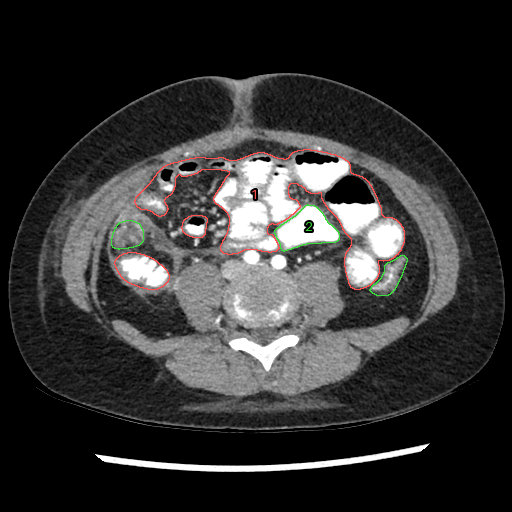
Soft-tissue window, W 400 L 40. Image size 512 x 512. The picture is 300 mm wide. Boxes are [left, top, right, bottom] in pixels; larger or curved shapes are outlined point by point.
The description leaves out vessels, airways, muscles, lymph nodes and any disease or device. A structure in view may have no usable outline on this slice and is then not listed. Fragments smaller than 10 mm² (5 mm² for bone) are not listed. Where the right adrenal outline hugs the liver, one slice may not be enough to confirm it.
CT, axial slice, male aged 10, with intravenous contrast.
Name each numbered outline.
1: small intestine
2: large intestine
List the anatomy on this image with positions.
Small intestine: outline 127,252 144,254 156,260 167,270 169,274 168,281 157,289 147,289 131,284 124,280 118,273 114,261 119,255; outline 303,149 327,152 347,160 350,171 371,185 381,213 396,219 403,227 401,250 389,260 378,261 378,276 366,287 354,289 348,283 344,257 351,239 323,202 321,193 310,193 296,183 289,185 288,193 300,207 285,220 268,226 267,232 273,235 279,247 271,252 245,249 227,254 220,250 229,217 213,197 229,173 226,170 202,169 187,176 179,174 172,193 164,200 168,208 164,215 140,209 134,202 156,173 173,162 195,157 236,160 257,152 285,159 292,152; outline 191,215 202,215 207,218 205,234 202,237 192,237 185,234 182,231 181,226 183,220; about 60.0 cm² on this slice
Large intestine: outline 125,220 132,220 140,224 143,230 143,241 139,245 133,247 119,249 114,248 111,245 112,233 116,225 119,222; outline 307,204 316,206 323,213 327,221 338,231 339,239 335,242 307,243 284,251 281,250 274,230 294,216; outline 400,255 404,255 407,258 407,261 395,289 388,295 376,295 372,293 369,289 381,277 384,271 384,265; about 12.0 cm² on this slice
Skeleton: outline 285,335 295,335 297,336 298,340 295,345 288,346 281,350 273,359 268,370 256,357 242,349 235,350 229,344 233,339 245,338 264,347; [233, 295, 250, 317]
Outer skin contour: outline 283,72 328,78 381,100 432,138 462,173 493,232 505,290 501,325 484,365 444,397 394,417 319,430 272,433 200,431 145,425 82,407 44,386 26,364 14,336 8,303 8,276 18,228 32,197 48,173 95,126 154,90 201,76 244,78